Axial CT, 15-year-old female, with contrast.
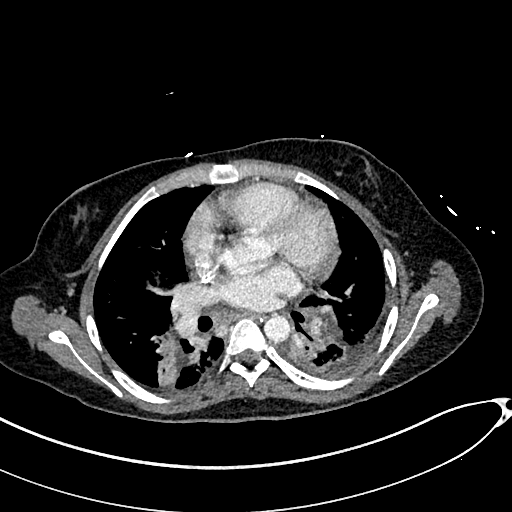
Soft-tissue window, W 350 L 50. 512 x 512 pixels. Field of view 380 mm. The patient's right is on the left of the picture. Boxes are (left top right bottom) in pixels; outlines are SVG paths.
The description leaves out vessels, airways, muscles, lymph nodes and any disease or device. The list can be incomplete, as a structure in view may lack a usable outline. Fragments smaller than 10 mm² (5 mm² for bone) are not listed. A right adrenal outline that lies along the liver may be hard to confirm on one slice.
On this slice:
Right breast: (69 199 101 246)
Right lung: outline M199 186L211 189L195 207L181 234L186 279L170 286L147 287L156 295L169 298L171 320L162 333L149 339L155 345L159 358L157 383L148 385L129 375L104 345L94 314V289L108 255L144 205L174 190Z; (178 367 198 386); (198 316 211 331); outline M213 338H219L223 342V348L216 358L208 355L203 359L202 355L208 351V348Z
Heart: outline M254 178L287 182L318 198L330 213L339 244V257L321 283L295 303L271 311L228 307L211 300L191 280L183 254L184 232L197 207L222 186Z
Spinal canal: (238 349 258 367)
Esophagus: (240 312 266 324)
Left lung: outline M320 193L340 202L364 224L381 255V309L373 324L352 343L345 339L340 324L341 315L335 311L331 301L341 303L350 298L355 285L351 283L343 291V297L332 295L324 287L340 260L342 247L334 216Z
Left breast: outline M340 149L352 150L359 153L374 168L393 203L395 210L390 216L386 217L376 213L332 171L330 159Z
Bones: outline M57 330L62 331L67 336L74 351L89 367L121 392L120 396L117 395L110 387L85 367L68 345L64 343L54 342L49 338L48 335L51 332Z; outline M88 316L92 318L95 324L101 349H98L92 343L88 335L86 327V320Z; outline M151 188H154L158 195L149 199L134 213L117 237L100 266V257L112 235L127 213Z; outline M114 370L124 374L135 384L147 392L167 401L161 403H154L136 397L130 393L116 379L113 373Z; (210 164 237 183); outline M244 319L253 322L263 336L264 343L268 347L271 346L282 359L296 369L312 377L323 380L339 381L349 379V381L340 387L333 389H317L299 385L283 371L268 355L265 349L256 351L250 347H246L236 353H231L229 356L231 361L221 370L224 356L227 353L226 350L230 344L232 330Z; outline M262 359L267 360L269 364L256 378L251 386L244 377L230 369V366L234 362H237L245 368V371L249 373L254 372L256 370L255 367Z; outline M298 173L304 174L324 185L331 190L337 197H334L322 189L308 183L296 181L295 178Z; outline M394 306L397 309V319L395 326L384 348L379 351L378 350L382 340L381 339L384 328L388 316Z; outline M431 293L437 296L438 302L433 307L425 310L421 314L407 341L395 355L384 372L380 374V369L385 361L412 330V327L416 320V316L425 297Z; (383 250 395 285)
Skin surface: outline M279 138H325L348 142L366 150L396 172L427 210L469 251L481 275L483 301L473 329L450 355L391 391L341 409L292 419L235 423H158L107 413L0 364V273L29 254L48 216L68 196L86 184L145 162L229 150Z